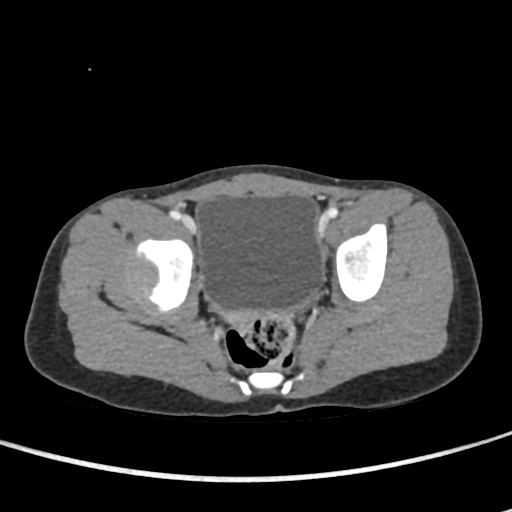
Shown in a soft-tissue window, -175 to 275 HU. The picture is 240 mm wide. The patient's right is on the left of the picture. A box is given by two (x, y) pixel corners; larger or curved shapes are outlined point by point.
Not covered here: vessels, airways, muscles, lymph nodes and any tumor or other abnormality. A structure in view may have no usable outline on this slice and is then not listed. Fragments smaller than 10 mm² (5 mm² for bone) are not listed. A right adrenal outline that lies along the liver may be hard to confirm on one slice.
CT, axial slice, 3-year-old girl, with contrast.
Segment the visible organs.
The bladder is at outline (288, 194) (309, 196) (319, 207) (317, 234) (323, 270) (317, 291) (304, 303) (287, 309) (227, 310) (212, 307) (204, 296) (200, 276) (195, 218) (197, 205) (216, 196); area 29.7 cm². Uterus with cervix: outline (217, 309) (225, 311) (271, 312) (243, 323) (232, 324) (223, 318) (216, 311); area 1.1 cm². The rectum is at outline (281, 312) (290, 313) (295, 325) (293, 351) (296, 361) (294, 366) (289, 371) (274, 369) (250, 372) (233, 368) (226, 356) (225, 330) (231, 326); area 7.9 cm². The bone is at outline (148, 239) (181, 240) (188, 246) (192, 255) (191, 274) (185, 297) (179, 305) (165, 311) (161, 310) (149, 298) (159, 281) (158, 268) (142, 252) (139, 254) (137, 251) (138, 246); (249, 372)-(282, 388); outline (374, 224) (383, 224) (386, 230) (386, 260) (383, 278) (374, 295) (362, 301) (352, 300) (343, 292) (339, 282) (336, 263) (337, 251) (342, 243) (366, 233). Body surface (skin): outline (247, 164) (288, 166) (340, 178) (394, 181) (411, 186) (435, 200) (457, 226) (471, 257) (479, 288) (481, 337) (464, 370) (422, 399) (383, 409) (324, 407) (274, 415) (173, 419) (115, 409) (55, 384) (34, 367) (25, 347) (26, 321) (46, 252) (68, 220) (116, 192).